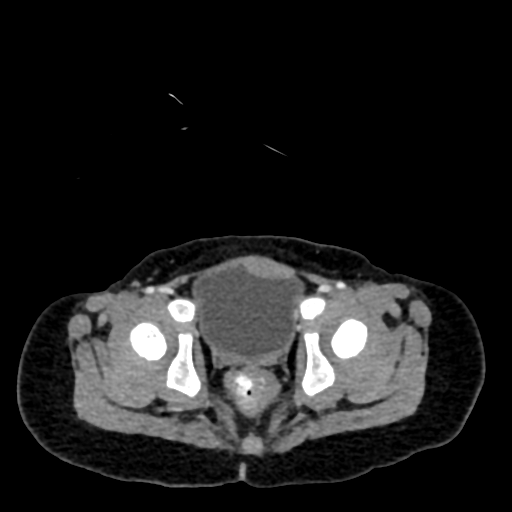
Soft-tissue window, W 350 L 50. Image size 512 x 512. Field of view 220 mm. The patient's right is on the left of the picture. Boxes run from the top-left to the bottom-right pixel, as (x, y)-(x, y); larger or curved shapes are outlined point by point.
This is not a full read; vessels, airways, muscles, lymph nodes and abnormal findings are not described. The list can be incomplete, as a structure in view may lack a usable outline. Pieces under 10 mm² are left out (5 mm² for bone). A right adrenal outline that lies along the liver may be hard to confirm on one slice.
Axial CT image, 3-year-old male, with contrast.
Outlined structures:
[{"structure": "head of the right femur", "location": ["(130, 322)-(165, 360)"], "area": "area 1.9 cm²"},
{"structure": "bladder", "location": ["outline (235, 264) (259, 274) (293, 278) (302, 286) (291, 344) (275, 356) (258, 361) (238, 359) (211, 347) (202, 334) (194, 284) (207, 272)"], "area": "area 15.1 cm²"},
{"structure": "rectum", "location": ["(224, 365)-(281, 417)"], "area": "area 4.0 cm²"},
{"structure": "head of the left femur", "location": ["(331, 319)-(367, 358)"], "area": "area 1.9 cm²"},
{"structure": "remaining bones", "location": ["outline (180, 334) (189, 334) (192, 339) (191, 362) (199, 380) (199, 389) (192, 396) (172, 387) (169, 387) (166, 383) (168, 378) (168, 370) (173, 360) (177, 356) (180, 348) (178, 337)", "(168, 300)-(194, 321)", "(300, 298)-(324, 319)", "(302, 333)-(334, 395)"]},
{"structure": "body surface (skin)", "location": ["outline (242, 234) (282, 235) (340, 246) (386, 269) (438, 284) (456, 294) (477, 323) (485, 355) (481, 390) (457, 434) (437, 447) (348, 480) (278, 488) (246, 485) (176, 488) (125, 482) (70, 465) (44, 449) (22, 419) (16, 387) (25, 340) (42, 311) (64, 296) (112, 283) (142, 259) (163, 248) (199, 238)"]}]